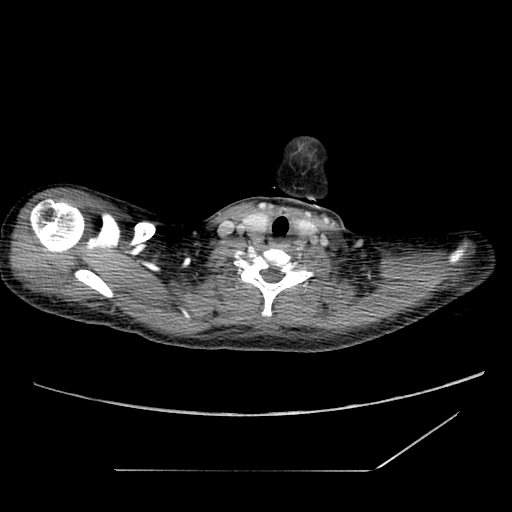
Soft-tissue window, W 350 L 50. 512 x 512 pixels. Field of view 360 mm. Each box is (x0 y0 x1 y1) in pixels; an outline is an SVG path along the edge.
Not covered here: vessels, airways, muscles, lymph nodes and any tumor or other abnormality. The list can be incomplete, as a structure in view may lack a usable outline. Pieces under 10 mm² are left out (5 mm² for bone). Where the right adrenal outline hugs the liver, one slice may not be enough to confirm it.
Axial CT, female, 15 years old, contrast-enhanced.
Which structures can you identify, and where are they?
Vertebral canal at (264 269 280 282). Esophagus: (272 239 288 247). Bone: (31 202 83 251); outline M79 270H88L96 275L109 288L111 291V295H104L81 281L76 276V273Z; outline M105 215L110 216L117 226L119 232L117 242L114 245H95L91 247L89 245V242L91 240L96 239L99 236L104 224Z; (134 223 154 243); outline M273 249L281 250L289 257L288 262L295 272L306 271L310 275L299 283L280 291L271 302V312L266 315L263 313L265 299L261 290L257 286L245 281L242 278L243 268L236 262L238 260H242L251 265L254 262V256L263 257L265 252Z with a hole M266 259L275 261L282 267L285 273V276L275 284L265 282L259 274V271L267 265L265 262Z; (450 248 464 262). Body surface (skin): outline M303 136L315 139L323 147L326 157L324 201L350 229L364 234L404 236L471 230L488 240L494 253L492 270L466 298L464 310L458 313L439 311L375 339L334 350L198 349L159 343L126 331L42 311L19 298L1 281V223L22 197L37 188L74 184L172 220L195 222L239 200L272 192L287 146Z.